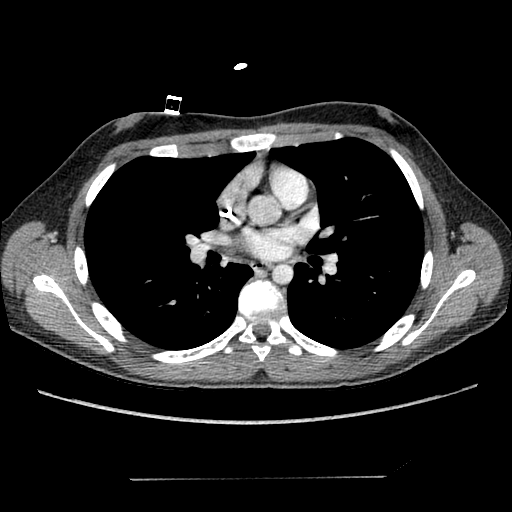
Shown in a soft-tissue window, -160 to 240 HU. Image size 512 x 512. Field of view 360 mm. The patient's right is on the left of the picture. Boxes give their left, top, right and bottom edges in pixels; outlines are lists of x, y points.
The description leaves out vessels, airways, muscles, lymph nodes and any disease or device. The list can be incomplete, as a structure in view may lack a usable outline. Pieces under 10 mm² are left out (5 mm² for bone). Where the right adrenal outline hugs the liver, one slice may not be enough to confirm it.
Pediatric CT, axial slice, male, 15 years old, with intravenous and oral contrast.
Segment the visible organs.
[{"structure": "spinal canal", "location": ["left=251, top=321, right=271, bottom=337"]},
{"structure": "right lung", "location": ["outline (246, 152) (253, 153) (252, 158) (215, 198) (219, 217) (217, 224) (197, 235) (186, 233) (183, 236) (184, 245) (189, 249) (189, 260) (202, 271) (209, 265) (206, 259) (211, 251) (218, 254) (221, 268) (232, 263) (251, 269) (252, 274) (237, 294) (233, 319) (212, 339) (186, 349) (168, 349) (142, 339) (127, 329) (106, 306) (90, 277) (84, 230) (92, 203) (115, 172) (142, 156) (193, 159) with a hole (174, 298) (177, 301) (173, 306) (163, 304)"]},
{"structure": "left lung", "location": ["outline (342, 138) (368, 142) (395, 163) (411, 191) (423, 226) (419, 279) (409, 303) (380, 335) (355, 347) (333, 347) (309, 337) (294, 326) (288, 312) (288, 287) (294, 277) (294, 267) (299, 263) (312, 267) (308, 259) (314, 254) (306, 248) (309, 242) (314, 237) (319, 240) (329, 238) (336, 231) (336, 224) (321, 225) (315, 183) (282, 161) (280, 150) with a hole (376, 213) (380, 215) (378, 218) (351, 221) with a hole (331, 251) (338, 254) (338, 272) (322, 286) (316, 278) (316, 272) (321, 269) (318, 255)"]},
{"structure": "heart", "location": ["outline (256, 159) (274, 160) (294, 169) (309, 179) (316, 190) (319, 227) (296, 254) (283, 261) (247, 255) (219, 225) (218, 196) (242, 168)"]},
{"structure": "esophagus", "location": ["left=250, top=261, right=271, bottom=271"]},
{"structure": "bones", "location": ["outline (42, 274) (47, 275) (53, 279) (64, 293) (77, 316) (92, 331) (104, 337) (112, 345) (113, 349) (111, 351) (108, 351) (77, 322) (68, 306) (60, 297) (52, 292) (42, 292) (35, 286) (33, 279) (36, 276)", "left=74, top=248, right=87, bottom=283", "outline (111, 165) (113, 165) (112, 172) (91, 202) (87, 204) (85, 198) (92, 182) (103, 170)", "outline (95, 303) (104, 307) (118, 322) (123, 337) (122, 341) (110, 334) (98, 321) (93, 312) (93, 304)", "left=150, top=145, right=177, bottom=156", "outline (237, 317) (241, 317) (244, 320) (246, 327) (250, 325) (251, 326) (251, 332) (255, 338) (252, 342) (249, 343) (246, 341) (242, 341) (239, 338) (245, 331) (244, 328) (235, 333) (221, 349) (195, 360) (191, 360) (190, 362) (188, 361) (180, 363) (168, 363) (154, 357) (155, 355) (166, 351) (189, 350) (207, 344) (225, 332) (235, 322)", "left=232, top=134, right=275, bottom=151", "left=239, top=280, right=281, bottom=316", "left=252, top=346, right=270, bottom=361", "outline (284, 316) (288, 318) (291, 325) (301, 334) (315, 342) (333, 349) (334, 353) (330, 356) (320, 356) (308, 351) (300, 345) (282, 327) (279, 329) (280, 333) (285, 338) (285, 340) (276, 344) (270, 343) (268, 341) (268, 337) (271, 333) (270, 322) (278, 323) (280, 319)", "left=289, top=346, right=301, bottom=355", "outline (409, 315) (413, 316) (413, 319) (407, 331) (391, 345) (383, 349) (377, 350) (376, 348) (383, 341) (386, 332) (400, 319)", "outline (392, 150) (401, 156) (413, 172) (421, 191) (421, 197) (423, 201) (422, 207) (418, 204) (408, 180) (394, 159) (392, 155)", "outline (468, 269) (472, 270) (475, 273) (474, 279) (466, 286) (455, 289) (442, 302) (435, 315) (425, 328) (408, 344) (403, 344) (403, 340) (410, 333) (418, 330) (430, 318) (437, 304) (453, 284) (456, 278) (464, 270)", "left=421, top=252, right=432, bottom=287"]},
{"structure": "skin surface", "location": ["outline (319, 102) (362, 102) (382, 106) (398, 114) (425, 137) (459, 179) (510, 229) (510, 295) (502, 314) (492, 325) (451, 351) (393, 379) (361, 387) (322, 391) (210, 391) (136, 385) (76, 365) (13, 329) (1, 295) (1, 223) (98, 128) (129, 114) (167, 108) (225, 116) (258, 116)"]}]